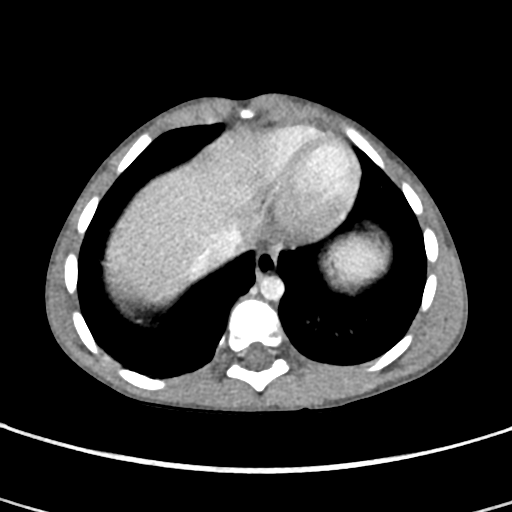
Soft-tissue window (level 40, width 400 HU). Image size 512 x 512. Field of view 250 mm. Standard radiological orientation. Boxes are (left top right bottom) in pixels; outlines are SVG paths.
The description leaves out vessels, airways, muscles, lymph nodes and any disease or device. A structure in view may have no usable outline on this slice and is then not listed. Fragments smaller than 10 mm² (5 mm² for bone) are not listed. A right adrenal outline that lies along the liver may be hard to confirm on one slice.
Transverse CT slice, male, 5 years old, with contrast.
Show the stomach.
Outline M362 232H380L385 236L389 246L388 263L379 275L354 289L349 291L338 289L327 275L324 255L336 240Z.
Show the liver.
Outline M239 122L253 128L259 190L270 225L268 235L256 245L239 251L242 241L240 230L234 225H222L208 237L203 249L189 263L188 281L168 308L148 323L130 319L111 301L104 286L103 259L112 227L145 184L159 174L185 164Z.
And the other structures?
- Right lung: outline M214 125L221 127L215 136L153 174L122 203L104 230L93 256L96 262L94 277L99 281L96 285L110 310L134 330L152 334L177 324L182 313L179 307L185 299L219 279L238 260L252 258L253 282L231 304L225 326L208 361L189 371L166 377L140 372L102 347L84 318L78 295L80 250L103 198L132 162L158 137L179 128Z
- Spinal canal: (243 343 271 370)
- Heart: outline M302 124L324 129L341 138L357 160L359 180L352 203L336 227L312 241L293 245L284 239L264 198L255 135L263 129Z
- Esophagus: (256 251 275 274)
- Left lung: outline M359 151L393 183L411 209L423 238L425 282L411 322L393 345L359 363H330L312 359L299 351L284 330L278 309L286 285L278 272V260L287 252L310 250L311 263L319 280L340 300L354 301L372 293L388 280L395 264V245L391 234L374 217L352 219L362 181Z
- Bones: (64 254 77 292); outline M76 312L82 317L96 347V352H93L88 348L79 336L73 321V315Z; (77 197 97 232); outline M143 135H147L150 141L125 168L121 171H118V166L124 156L138 139Z; outline M121 370H128L145 376L152 380H158L162 382L164 385L158 389L141 388L123 378L119 373Z; outline M278 359L283 360L287 365L288 369L267 383L259 391L249 383L238 378L230 377L227 374V371L233 365H237L249 371L260 372L269 369L273 363Z; (229 299 280 351); (241 110 252 117); outline M348 129L355 131L370 145L380 157L383 166L376 163L351 139L347 133Z; outline M406 336H410L411 340L408 346L396 358L377 370L369 369Z; (402 183 422 213); (422 275 436 309); (424 229 438 261)
- Skin surface: outline M260 94L299 96L352 118L376 136L417 177L449 231L463 271L467 319L461 338L455 348L424 375L340 407L235 411L229 408L177 407L129 397L75 363L52 332L46 313V274L60 231L100 165L147 122L197 98L221 96L243 99Z